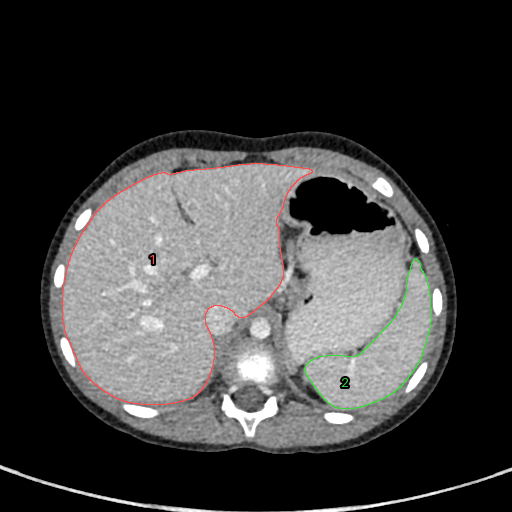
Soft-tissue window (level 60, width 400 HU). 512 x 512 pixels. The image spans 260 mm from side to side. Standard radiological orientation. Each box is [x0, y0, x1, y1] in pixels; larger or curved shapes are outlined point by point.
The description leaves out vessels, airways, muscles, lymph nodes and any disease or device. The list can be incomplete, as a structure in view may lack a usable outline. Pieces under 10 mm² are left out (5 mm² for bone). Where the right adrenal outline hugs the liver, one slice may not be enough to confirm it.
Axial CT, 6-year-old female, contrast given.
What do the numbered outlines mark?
1: liver
2: spleen
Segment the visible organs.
- Spinal canal: outline 246,384 255,385 263,392 264,395 263,401 260,405 251,410 247,410 241,407 234,398 235,392
- Liver: outline 250,163 312,170 290,188 276,219 283,265 280,284 264,303 245,317 238,317 220,305 207,310 205,323 213,340 214,359 206,383 193,397 167,404 140,404 123,401 105,392 80,368 62,319 66,268 80,234 107,200 148,176
- Spleen: outline 414,258 419,261 427,279 431,308 430,328 418,364 400,387 382,399 355,408 331,405 306,375 306,364 318,356 359,354 396,314 406,292 406,279
- Stomach: outline 320,172 351,180 394,213 406,242 405,275 402,295 393,315 364,346 350,353 316,355 299,364 286,352 283,330 289,311 308,284 309,275 301,267 296,251 297,237 303,230 288,225 283,211 295,184 310,174
- Bones: [54, 265, 64, 286]; [60, 338, 74, 365]; [75, 210, 90, 229]; [124, 404, 156, 417]; outline 225,395 229,397 238,409 248,413 257,412 261,410 271,397 275,398 277,409 273,415 262,419 255,427 253,435 249,436 246,434 240,422 234,417 229,417 223,410 222,403; outline 261,353 265,354 269,358 273,367 268,373 269,376 264,381 244,379 239,373 239,361 246,354 248,356 252,356 254,354; [325, 412, 351, 423]; [373, 178, 392, 196]; [406, 363, 426, 391]; [416, 230, 428, 252]; [432, 289, 442, 314]
- Skin surface: outline 180,130 211,130 243,136 292,132 335,134 376,154 413,191 435,222 447,249 455,282 456,317 453,344 441,377 426,400 406,420 363,445 335,453 282,454 251,449 197,452 160,447 136,439 100,420 73,395 54,365 42,326 40,287 51,240 74,200 114,159 144,140